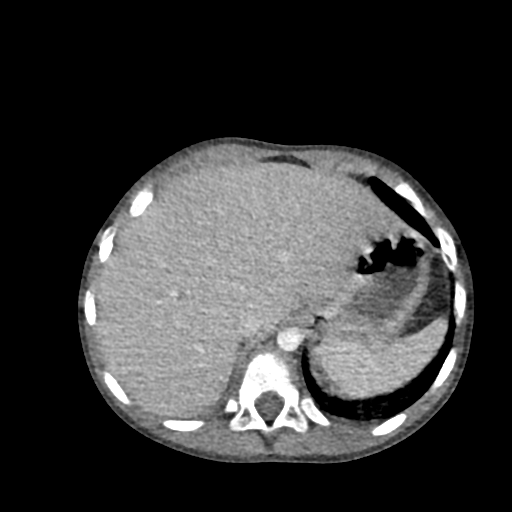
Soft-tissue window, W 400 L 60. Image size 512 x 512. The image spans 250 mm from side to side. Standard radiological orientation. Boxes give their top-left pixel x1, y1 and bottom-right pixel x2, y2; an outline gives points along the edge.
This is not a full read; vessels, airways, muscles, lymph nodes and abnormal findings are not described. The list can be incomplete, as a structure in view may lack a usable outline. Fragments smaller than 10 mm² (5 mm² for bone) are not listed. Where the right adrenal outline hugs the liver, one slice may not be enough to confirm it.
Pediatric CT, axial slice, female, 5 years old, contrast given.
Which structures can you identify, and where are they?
The spinal canal is at x1=256 y1=393 x2=281 y2=417. The left lung is at outline [373, 179, 376, 179, 384, 184, 423, 219, 423, 221, 433, 235, 435, 240, 433, 242, 421, 231, 413, 225, 411, 225, 377, 193, 372, 186]. Liver: outline [256, 163, 300, 166, 352, 182, 374, 197, 396, 219, 399, 227, 377, 228, 368, 233, 355, 249, 339, 285, 330, 296, 298, 308, 272, 326, 246, 336, 239, 344, 223, 391, 207, 410, 187, 417, 150, 412, 138, 405, 118, 383, 100, 351, 97, 299, 108, 258, 126, 227, 174, 183, 208, 170]. Spleen: outline [441, 316, 447, 318, 447, 328, 436, 352, 411, 378, 387, 391, 363, 397, 348, 395, 328, 377, 315, 354, 315, 348, 319, 344, 356, 349, 387, 346, 411, 336]. Stomach at outline [389, 228, 412, 234, 421, 242, 428, 256, 429, 275, 425, 291, 406, 321, 388, 341, 371, 347, 331, 342, 310, 331, 302, 321, 302, 313, 325, 304, 341, 285, 362, 242, 372, 233]. Bones: x1=85 y1=291 x2=95 y2=324; x1=99 y1=229 x2=113 y2=261; x1=104 y1=372 x2=129 y2=403; x1=130 y1=190 x2=152 y2=216; x1=164 y1=420 x2=202 y2=431; x1=226 y1=399 x2=237 y2=411; outline [267, 353, 272, 354, 285, 366, 289, 383, 297, 391, 297, 404, 306, 425, 303, 431, 297, 431, 287, 425, 267, 431, 260, 428, 232, 428, 231, 422, 241, 409, 239, 391, 248, 366, 259, 354] with a hole [268, 389, 275, 390, 285, 400, 284, 406, 271, 428, 266, 427, 253, 404, 261, 392]; x1=302 y1=398 x2=328 y2=425; x1=373 y1=414 x2=405 y2=435; outline [402, 183, 406, 184, 418, 198, 425, 215, 422, 214, 415, 207, 414, 203, 410, 199, 396, 191, 395, 188]; x1=434 y1=350 x2=455 y2=387; x1=437 y1=228 x2=456 y2=265; x1=455 y1=284 x2=465 y2=317. Skin surface: outline [215, 137, 250, 138, 280, 144, 338, 144, 374, 152, 410, 173, 452, 223, 465, 249, 473, 281, 474, 316, 469, 350, 461, 375, 447, 400, 406, 438, 371, 455, 334, 463, 214, 461, 177, 451, 136, 431, 112, 410, 98, 391, 84, 358, 78, 329, 78, 291, 92, 241, 122, 195, 147, 169, 182, 146].